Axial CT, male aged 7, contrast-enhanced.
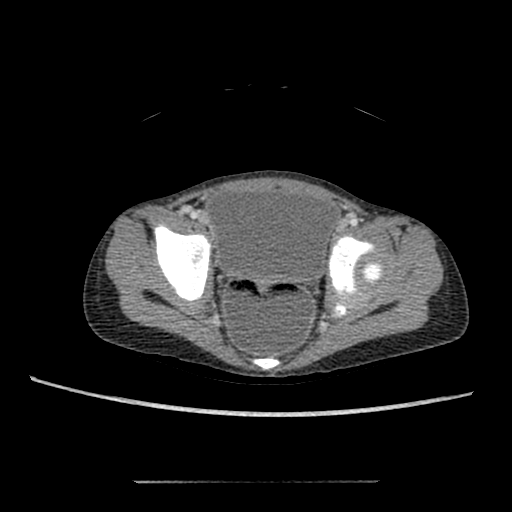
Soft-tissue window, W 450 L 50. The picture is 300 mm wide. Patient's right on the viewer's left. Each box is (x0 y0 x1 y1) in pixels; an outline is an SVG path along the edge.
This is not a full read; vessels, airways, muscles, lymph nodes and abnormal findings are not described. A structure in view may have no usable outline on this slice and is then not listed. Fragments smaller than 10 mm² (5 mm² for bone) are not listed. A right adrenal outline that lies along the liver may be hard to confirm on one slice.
Structures:
- Urinary bladder: outline M236 187L302 190L332 199L338 205L340 215L327 243L324 272L305 281L224 273L216 258L208 201L214 192Z; 35.9 cm²
- Rectum: outline M231 278L289 281L306 288L315 300V312L304 341L291 351L277 356L252 355L235 347L226 330L221 310L222 293Z; 21.2 cm²
- Left femoral head: (363 262 382 281); 1.2 cm²
- Other bones: outline M161 225L172 234H199L208 241L207 275L203 291L196 299L188 300L178 295L162 271L156 252L155 235V229Z; (254 358 278 368); outline M346 236L361 242H366L372 247L366 252L362 253L355 261L352 272L354 283L353 286L355 288L353 292L343 290L341 293H339L332 284L329 262L334 246L341 238Z; (336 305 345 314)
- Skin surface: outline M260 170L298 172L320 178L427 226L447 247L463 281L468 321L462 334L445 345L416 353L338 371L278 379L233 375L169 357L133 351L99 337L86 318L83 290L90 260L113 221L141 202L212 178Z